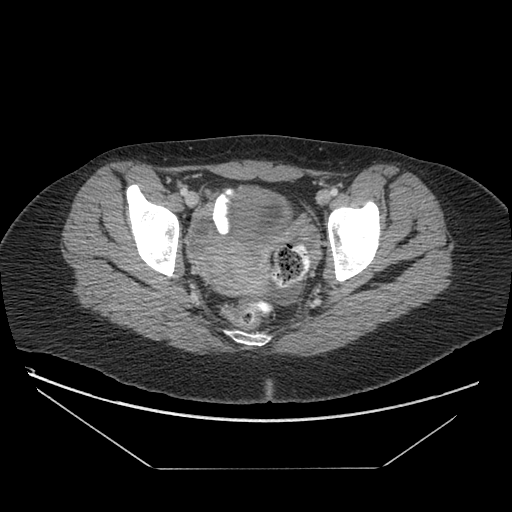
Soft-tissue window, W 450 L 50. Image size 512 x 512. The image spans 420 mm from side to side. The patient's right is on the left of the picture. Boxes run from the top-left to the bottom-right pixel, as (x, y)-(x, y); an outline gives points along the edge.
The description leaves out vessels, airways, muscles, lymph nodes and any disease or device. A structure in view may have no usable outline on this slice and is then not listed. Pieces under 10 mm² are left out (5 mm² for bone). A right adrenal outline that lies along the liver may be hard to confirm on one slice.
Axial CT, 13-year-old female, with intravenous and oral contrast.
On this slice:
[{"structure": "small intestine", "location": ["(212, 189)-(233, 234)"]},
{"structure": "large intestine", "location": ["(272, 243)-(309, 287)"]},
{"structure": "urinary bladder", "location": ["(230, 185)-(290, 232)"]},
{"structure": "rectum", "location": ["(220, 298)-(273, 331)"]},
{"structure": "uterus and cervix", "location": ["outline (238, 232) (262, 234) (272, 240) (269, 254) (269, 279) (266, 288) (261, 292) (248, 295) (221, 293) (210, 286) (196, 266) (196, 256) (212, 238)"]},
{"structure": "gonads (ovaries)", "location": ["(186, 217)-(212, 256)", "(270, 284)-(301, 305)", "(303, 224)-(319, 249)"]},
{"structure": "skeleton", "location": ["outline (134, 184) (137, 185) (149, 202) (166, 208) (178, 221) (178, 246) (174, 270) (170, 276) (150, 267) (138, 253) (129, 220) (129, 205) (126, 194) (127, 189)", "(225, 331)-(232, 334)", "outline (236, 331) (251, 335) (264, 335) (265, 337) (260, 337) (258, 339) (255, 337) (251, 337) (249, 335) (235, 332)", "(235, 338)-(264, 345)", "(267, 337)-(269, 340)", "outline (369, 201) (376, 205) (379, 212) (379, 238) (376, 252) (373, 259) (361, 271) (340, 281) (335, 276) (327, 227) (328, 219) (331, 213) (338, 208) (361, 208)"]},
{"structure": "outer skin contour", "location": ["outline (245, 134) (274, 134) (383, 148) (443, 164) (487, 188) (503, 203) (510, 222) (510, 290) (499, 326) (431, 365) (377, 389) (317, 403) (259, 403) (246, 407) (175, 399) (126, 385) (84, 365) (46, 353) (30, 353) (19, 347) (2, 296) (0, 240) (38, 193) (95, 157) (122, 146)"]}]